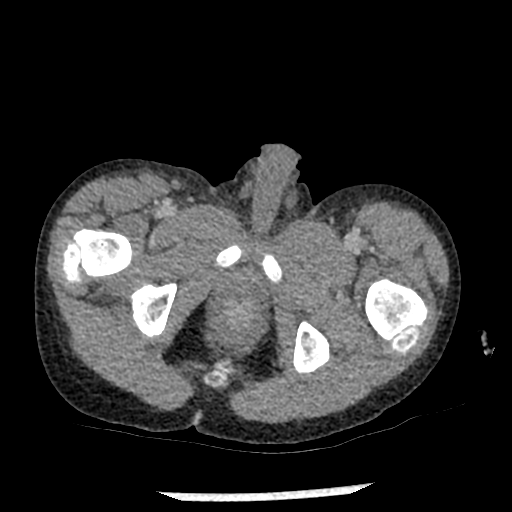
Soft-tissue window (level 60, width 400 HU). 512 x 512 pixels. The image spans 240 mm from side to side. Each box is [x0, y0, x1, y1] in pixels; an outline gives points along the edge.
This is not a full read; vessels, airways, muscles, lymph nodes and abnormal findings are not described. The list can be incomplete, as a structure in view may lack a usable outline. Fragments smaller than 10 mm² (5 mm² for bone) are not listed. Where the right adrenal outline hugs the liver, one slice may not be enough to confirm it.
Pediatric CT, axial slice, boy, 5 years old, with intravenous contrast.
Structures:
The rectum is at [212, 294, 261, 347]. The prostate is at [233, 270, 257, 292]. The right proximal femur is at [64, 230, 130, 280]. Left proximal femur: outline 382,280 411,290 421,299 425,308 423,320 409,326 410,328 416,327 419,332 415,341 404,351 395,348 391,339 384,337 374,328 366,312 368,292 375,283. The other bones are at [131, 283, 176, 336]; [216, 245, 241, 266]; [262, 255, 281, 281]; [293, 321, 329, 372]. Skin surface at outline 271,145 284,146 295,154 303,181 316,194 329,194 359,184 386,184 419,197 441,218 457,253 460,294 451,334 429,374 409,395 371,421 329,437 294,445 251,445 190,431 145,431 95,419 73,407 51,382 40,357 35,331 36,252 44,221 56,199 78,176 112,160 162,162 220,180 232,175.